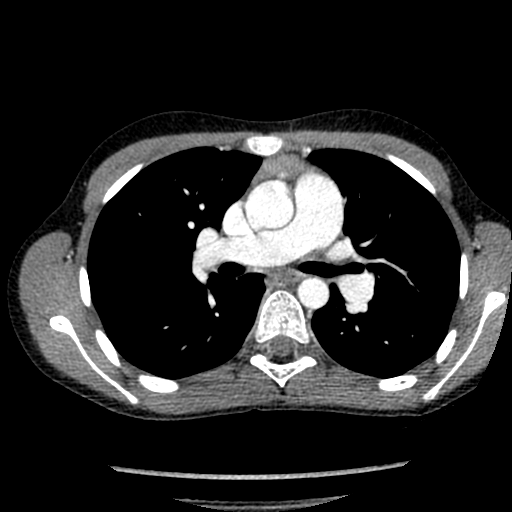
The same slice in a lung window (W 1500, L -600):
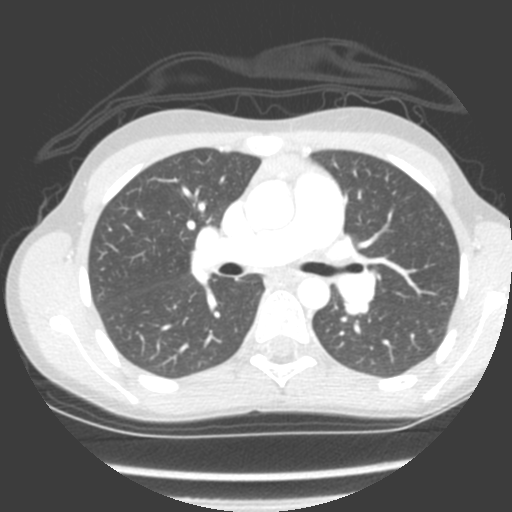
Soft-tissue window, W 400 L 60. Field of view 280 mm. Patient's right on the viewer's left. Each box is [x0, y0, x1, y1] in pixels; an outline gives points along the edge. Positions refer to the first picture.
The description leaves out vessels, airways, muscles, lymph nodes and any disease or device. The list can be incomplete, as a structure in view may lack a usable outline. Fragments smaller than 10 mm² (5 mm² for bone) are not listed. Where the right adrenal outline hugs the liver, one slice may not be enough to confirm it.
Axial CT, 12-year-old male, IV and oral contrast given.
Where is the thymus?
Outline 287,153 294,154 306,162 308,165 306,169 303,171 277,171 258,181 253,181 262,163 266,159 279,154; about 2.5 cm² on this slice.
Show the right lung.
Outline 194,148 241,152 256,156 260,163 241,195 224,211 219,225 207,224 198,231 191,250 191,274 205,287 207,303 212,310 216,300 207,285 208,280 212,274 218,273 223,264 232,262 240,266 244,274 259,274 264,289 251,326 239,348 228,359 181,377 164,377 129,361 110,339 92,299 88,254 94,228 104,207 150,165; about 82.7 cm² on this slice.
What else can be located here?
Spinal canal: [269, 336, 293, 356]
Left lung: outline 320,150 360,152 398,168 431,195 455,235 459,250 457,296 445,334 430,355 397,375 382,377 342,364 323,347 312,327 315,313 330,300 333,287 340,295 347,314 355,316 368,311 376,280 380,277 369,268 371,264 385,264 401,274 411,286 414,285 406,269 385,257 366,257 358,251 371,244 378,235 376,233 355,243 345,231 348,197 336,180 312,159 311,155; [326, 264, 363, 275]; about 63.4 cm² on this slice
Esophagus: [276, 271, 301, 283]
Skeleton: outline 57,315 62,315 68,319 72,325 81,346 95,365 110,379 136,398 136,402 133,403 130,401 114,385 101,376 82,355 76,343 68,334 52,328 49,324 50,318; [79, 268, 90, 305]; outline 97,330 102,332 112,345 117,355 119,365 115,365 112,363 103,352 96,338; outline 140,164 141,167 138,171 110,198 104,201 103,198 108,189 126,172; [139, 375, 177, 392]; [248, 136, 281, 155]; outline 258,354 264,356 268,362 278,365 292,363 305,356 312,358 315,361 315,363 312,366 305,367 302,370 290,376 281,386 272,377 251,363 251,358; [255, 290, 307, 342]; [379, 375, 416, 390]; outline 390,155 403,160 416,169 433,186 434,192 430,191 406,171 395,164 388,157; outline 491,291 502,293 505,297 505,300 489,313 483,323 481,331 473,347 465,359 441,385 435,395 431,398 426,399 424,395 447,375 469,347 477,331 482,316 485,298; [436, 330, 456, 362]; [460, 255, 468, 297]
Outer skin contour: outline 347,108 385,112 425,131 444,148 472,189 510,221 510,301 483,372 460,400 439,412 417,417 248,411 183,421 152,421 105,409 56,383 32,362 16,336 8,312 6,291 10,268 21,245 61,202 86,159 104,139 136,120 166,111 189,110 250,120 283,120